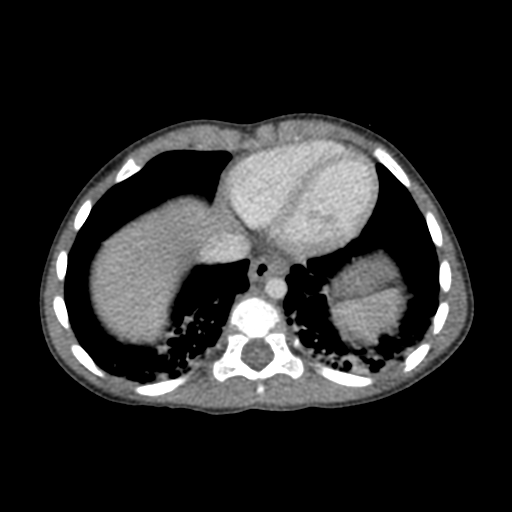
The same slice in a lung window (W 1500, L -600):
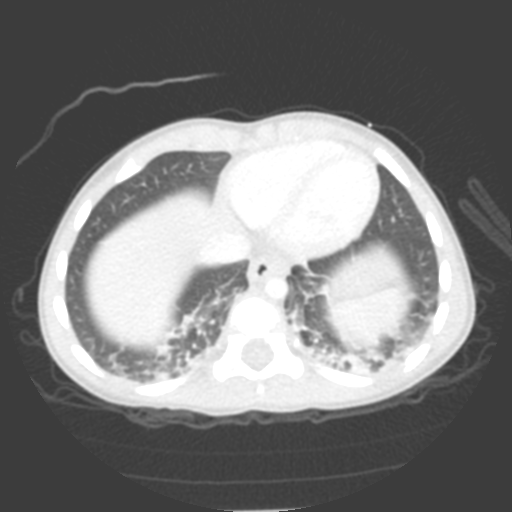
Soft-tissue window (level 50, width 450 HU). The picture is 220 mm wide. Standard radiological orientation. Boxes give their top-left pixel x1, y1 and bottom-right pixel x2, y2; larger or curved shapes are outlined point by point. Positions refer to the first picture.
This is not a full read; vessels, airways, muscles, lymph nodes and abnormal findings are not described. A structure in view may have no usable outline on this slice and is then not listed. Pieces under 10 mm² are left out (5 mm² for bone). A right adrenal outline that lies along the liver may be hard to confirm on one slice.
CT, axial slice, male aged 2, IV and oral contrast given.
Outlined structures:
- Right lung: outline [173, 150, 223, 151, 230, 158, 209, 195, 186, 192, 169, 197, 128, 220, 100, 242, 87, 274, 89, 304, 96, 320, 106, 334, 122, 345, 149, 348, 158, 355, 164, 355, 172, 347, 172, 339, 184, 334, 194, 320, 192, 314, 187, 314, 176, 322, 172, 315, 176, 298, 195, 267, 244, 261, 247, 263, 248, 285, 234, 296, 221, 332, 212, 345, 193, 355, 188, 352, 183, 364, 174, 368, 173, 375, 157, 370, 152, 379, 139, 381, 103, 369, 76, 337, 64, 295, 68, 255, 99, 199, 154, 157]
- Liver: outline [219, 185, 226, 204, 250, 239, 249, 252, 232, 260, 190, 262, 171, 292, 164, 329, 157, 338, 137, 341, 116, 333, 100, 317, 91, 291, 92, 270, 101, 247, 142, 216, 175, 201, 187, 199, 210, 206]
- Heart: outline [312, 139, 341, 142, 366, 156, 375, 170, 377, 192, 363, 224, 352, 238, 331, 249, 299, 256, 282, 249, 239, 217, 228, 199, 226, 178, 238, 163, 256, 152]
- Spinal canal: outline [254, 339, 264, 340, 271, 347, 271, 360, 266, 365, 260, 368, 254, 368, 249, 366, 243, 361, 241, 356, 241, 351, 244, 345]
- Esophagus: outline [261, 253, 267, 253, 269, 255, 274, 264, 274, 270, 269, 278, 263, 281, 254, 281, 250, 278, 250, 265, 254, 257, 257, 254]
- Left lung: outline [379, 165, 406, 189, 425, 221, 437, 258, 435, 311, 427, 317, 427, 324, 422, 330, 410, 333, 403, 328, 415, 294, 398, 261, 383, 246, 374, 246, 353, 254, 331, 274, 325, 275, 324, 282, 315, 291, 324, 299, 325, 318, 341, 343, 341, 349, 306, 345, 300, 333, 308, 328, 297, 320, 296, 309, 288, 311, 284, 305, 289, 290, 286, 278, 294, 267, 303, 268, 308, 276, 314, 276, 310, 269, 313, 262, 342, 251, 360, 237, 378, 201, 380, 180, 376, 168]
- Stomach: outline [374, 254, 383, 254, 391, 260, 396, 269, 395, 276, 388, 283, 373, 291, 346, 300, 337, 299, 332, 293, 332, 287, 337, 277, 352, 264]
- Spleen: outline [391, 288, 396, 288, 400, 292, 403, 304, 396, 321, 385, 330, 369, 337, 355, 337, 344, 333, 337, 327, 333, 318, 333, 312, 338, 304]
- Bones: x1=53 y1=296 x2=67 y2=327; x1=56 y1=251 x2=66 y2=279; x1=72 y1=345 x2=102 y2=375; x1=74 y1=200 x2=90 y2=229; x1=116 y1=159 x2=139 y2=181; x1=137 y1=379 x2=183 y2=395; outline [251, 298, 257, 298, 275, 310, 278, 320, 267, 332, 283, 334, 288, 350, 301, 361, 303, 370, 298, 377, 294, 378, 286, 373, 278, 372, 268, 377, 250, 379, 239, 374, 221, 381, 214, 376, 214, 364, 226, 352, 228, 337, 236, 334, 245, 335, 231, 322, 231, 319, 236, 307] with a hole [262, 336, 270, 344, 274, 358, 261, 371, 256, 372, 240, 359, 240, 353, 242, 346, 250, 337]; x1=258 y1=386 x2=263 y2=392; outline [323, 368, 329, 368, 339, 372, 361, 376, 368, 378, 371, 381, 370, 383, 363, 386, 343, 385, 325, 377, 321, 372]; outline [377, 149, 380, 149, 385, 152, 400, 167, 405, 174, 409, 182, 409, 185, 404, 184, 378, 158, 375, 154]; x1=405 y1=344 x2=429 y2=371; x1=427 y1=213 x2=442 y2=245; x1=434 y1=303 x2=448 y2=333; x1=440 y1=261 x2=451 y2=291
- Skin surface: outline [294, 113, 334, 116, 371, 130, 405, 158, 432, 194, 457, 240, 472, 290, 471, 322, 453, 353, 433, 371, 400, 391, 366, 403, 333, 408, 205, 413, 114, 401, 91, 391, 73, 378, 56, 360, 47, 344, 41, 323, 40, 291, 58, 231, 89, 182, 124, 149, 174, 124, 192, 120, 252, 122]